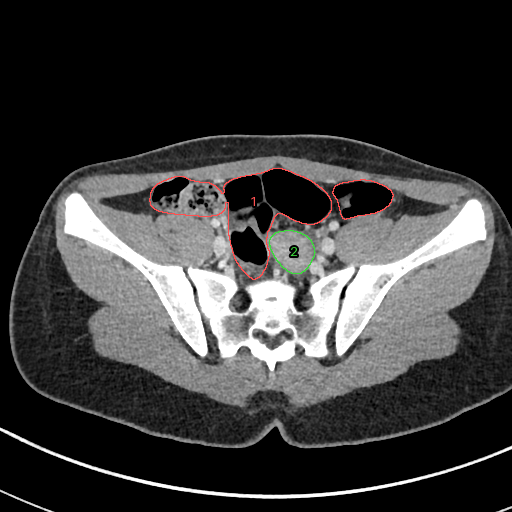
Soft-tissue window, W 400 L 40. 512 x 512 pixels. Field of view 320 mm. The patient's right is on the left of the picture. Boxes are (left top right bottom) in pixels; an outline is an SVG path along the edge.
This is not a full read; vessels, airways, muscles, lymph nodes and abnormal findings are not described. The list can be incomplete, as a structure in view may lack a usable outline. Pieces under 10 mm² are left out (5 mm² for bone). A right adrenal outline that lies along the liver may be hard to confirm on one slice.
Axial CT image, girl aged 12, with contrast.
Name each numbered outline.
1: large intestine
2: uterus and cervix
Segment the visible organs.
Large intestine: outline M272 168L291 171L317 184L329 196L331 210L314 224L301 223L278 213L267 232L269 256L266 267L255 279L249 277L234 258L228 235L227 202L221 213L211 216L167 213L150 205L152 188L174 176L209 182L222 193L224 184L229 180Z; (332 179 393 219)
Uterus and cervix: (269 230 315 273)
Skeleton: outline M74 193L79 194L97 218L136 253L159 265L181 267L191 286L193 300L200 314L207 348L204 355H200L185 340L150 281L133 264L101 246L64 231L65 201Z; outline M350 266L354 271L341 288L337 311L325 334L326 353L309 356L296 341L294 354L286 360L276 361L272 370L247 345H241L232 356L222 355L219 339L212 331L210 319L201 309L197 288L188 273L191 267L230 277L236 289L228 308L236 314L242 315L252 303L249 287L266 281H279L293 288V307L296 312L303 313L314 305L310 291L312 285L322 275L325 277Z with a hole M255 327L272 334L290 327L294 339L270 350L251 336Z; outline M473 199L480 203L483 211L485 238L425 261L397 279L360 333L339 355L336 349L337 322L346 290L360 266L385 265L406 257L441 232L465 204Z
Outer skin contour: outline M225 134H323L351 138L456 172L482 186L510 219L511 225L510 392L443 425L390 441L307 449L296 447L276 433H270L246 447L217 450L148 435L78 411L34 390L14 361L8 317L20 260L52 192L69 174L84 166L133 156L185 140Z